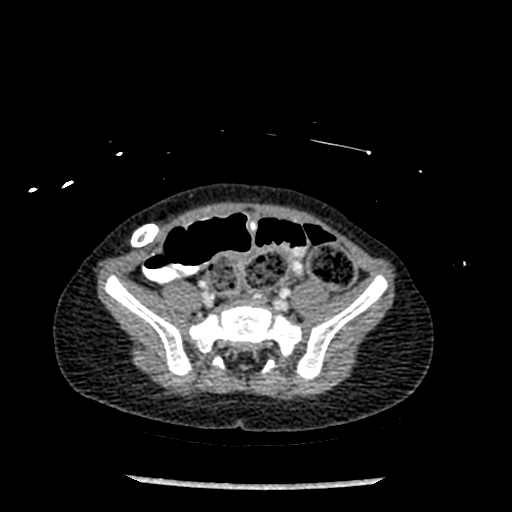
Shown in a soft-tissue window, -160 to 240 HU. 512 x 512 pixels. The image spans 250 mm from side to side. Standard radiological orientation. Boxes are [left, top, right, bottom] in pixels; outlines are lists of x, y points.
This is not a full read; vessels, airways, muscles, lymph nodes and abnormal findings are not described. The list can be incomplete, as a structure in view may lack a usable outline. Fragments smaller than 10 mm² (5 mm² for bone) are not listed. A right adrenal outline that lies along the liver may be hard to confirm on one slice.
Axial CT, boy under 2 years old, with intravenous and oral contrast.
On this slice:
[{"structure": "small bowel", "location": ["outline 240,210 320,224 338,239 319,243 307,251 303,261 305,278 301,281 291,278 292,259 278,246 265,247 248,256 218,253 200,271 162,285 143,276 141,262 155,248 167,228"]},
{"structure": "large bowel", "location": ["outline 268,248 283,250 291,260 289,273 281,285 261,292 240,291 226,298 217,297 210,291 204,278 204,269 216,256 227,253 250,257", "outline 329,242 335,242 341,245 352,257 358,269 358,276 355,283 341,292 334,291 317,283 311,279 304,270 308,252 315,246"]},
{"structure": "bone", "location": ["outline 111,276 114,276 143,306 171,324 179,332 182,349 190,365 190,369 186,373 179,375 169,368 164,343 154,327 106,291 105,287", "outline 240,306 262,308 270,312 268,330 274,326 276,317 281,316 291,325 300,329 300,339 287,355 282,353 280,344 273,338 266,338 258,342 217,338 212,342 210,349 203,352 198,346 198,341 191,336 190,328 200,324 210,315 216,316 217,324 220,327 222,325 222,312", "[213, 357, 223, 368]", "[262, 360, 274, 372]", "outline 379,275 386,281 387,285 385,289 375,301 348,320 336,331 324,352 319,372 312,378 301,376 297,371 298,364 307,352 312,329 336,316 351,305"]},
{"structure": "body surface (skin)", "location": ["outline 223,182 277,186 317,198 337,209 400,259 427,305 433,327 431,360 423,379 412,393 389,409 352,423 314,431 262,433 199,429 145,419 91,400 68,383 56,359 53,321 58,300 82,262 116,226 143,208 189,188"]}]